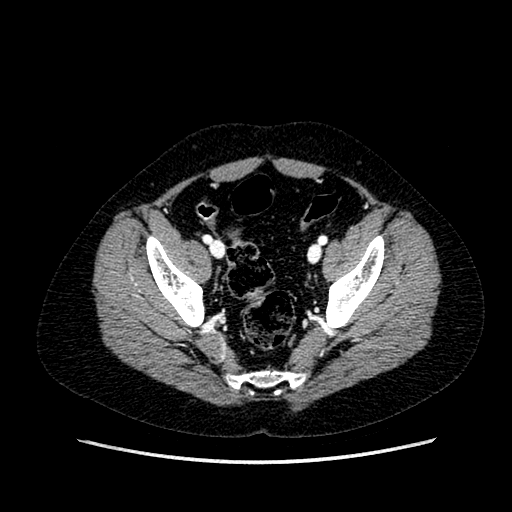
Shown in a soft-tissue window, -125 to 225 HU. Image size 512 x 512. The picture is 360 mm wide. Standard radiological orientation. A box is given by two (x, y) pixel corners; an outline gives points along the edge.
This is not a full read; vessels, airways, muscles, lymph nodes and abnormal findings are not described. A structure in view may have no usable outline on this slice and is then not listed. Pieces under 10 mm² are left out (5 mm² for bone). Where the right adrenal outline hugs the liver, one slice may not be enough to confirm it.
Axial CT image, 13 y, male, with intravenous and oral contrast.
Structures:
[{"structure": "small bowel", "location": ["(195, 200)-(219, 222)"]},
{"structure": "large bowel", "location": ["outline (233, 227) (241, 228) (243, 236) (260, 247) (276, 275) (276, 281) (272, 286) (244, 301) (239, 301) (232, 296) (224, 279) (224, 273) (228, 266) (224, 250) (232, 241) (232, 238) (227, 233)", "(230, 171)-(277, 217)", "outline (333, 191) (339, 192) (341, 194) (340, 200) (335, 209) (329, 215) (313, 221) (304, 227) (301, 227) (300, 220) (306, 211) (311, 197) (314, 194) (329, 193)"]},
{"structure": "rectum", "location": ["outline (274, 289) (283, 289) (291, 296) (295, 306) (295, 320) (288, 337) (281, 344) (271, 349) (263, 349) (256, 346) (246, 337) (242, 326) (242, 312) (250, 302)"]},
{"structure": "bone", "location": ["outline (150, 237) (154, 237) (161, 244) (169, 260) (202, 289) (204, 313) (200, 324) (191, 326) (186, 323) (160, 291) (147, 256) (146, 244)", "(224, 371)-(304, 388)", "outline (378, 236) (383, 240) (384, 251) (377, 279) (349, 319) (339, 327) (332, 327) (326, 319) (330, 286) (350, 272) (360, 262) (370, 242)"]},
{"structure": "body surface (skin)", "location": ["outline (295, 121) (334, 126) (368, 146) (407, 180) (462, 239) (479, 276) (485, 317) (475, 353) (459, 377) (441, 392) (390, 419) (338, 435) (310, 438) (265, 435) (200, 437) (159, 429) (79, 397) (52, 379) (43, 367) (36, 347) (40, 309) (59, 263) (97, 210) (139, 171) (192, 132) (230, 122) (272, 125)"]}]